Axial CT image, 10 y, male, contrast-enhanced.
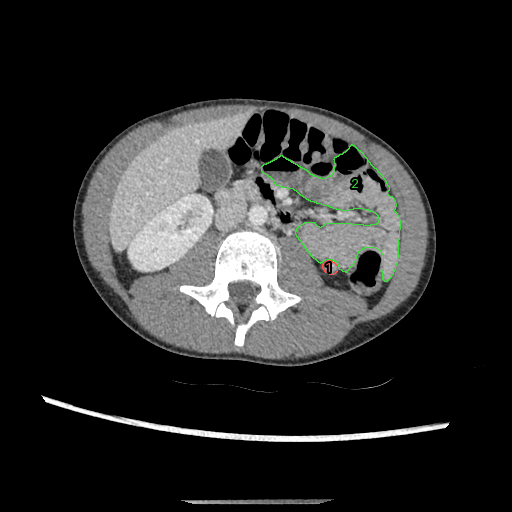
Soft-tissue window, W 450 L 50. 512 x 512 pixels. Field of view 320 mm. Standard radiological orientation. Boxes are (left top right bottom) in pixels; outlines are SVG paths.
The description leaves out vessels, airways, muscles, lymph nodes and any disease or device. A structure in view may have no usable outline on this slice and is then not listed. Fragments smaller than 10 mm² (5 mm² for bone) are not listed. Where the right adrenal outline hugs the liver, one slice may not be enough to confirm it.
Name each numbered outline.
1: left kidney
2: small intestine
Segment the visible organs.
Liver: outline M248 110L250 113L226 148L207 145L200 149L195 166L197 187L150 216L124 248L116 251L110 240L109 214L116 186L131 160L147 144L171 130Z
Right kidney: outline M189 193L201 194L210 201L213 217L207 229L180 258L169 266L149 272L134 268L127 256L128 246L133 237L153 216Z
Gallbladder: outline M207 147H214L221 150L225 154L230 166V177L228 181L223 186L213 190H207L201 187L198 182L197 175V163L200 152Z
Duodenum: outline M253 173H259L268 177L273 183L275 196L278 201L294 212L296 219L290 229L280 231L274 228L266 209L260 203L250 199H234L219 207L214 206L212 194L215 191L232 181L247 178Z
Large intestine: outline M264 108H276L332 136L346 140L349 144L347 148L331 158V173L326 176L316 175L280 153L246 176L234 178L226 150L251 113Z; outline M366 248H373L377 250L382 256L380 288L375 293L370 295H362L355 292L350 287L347 278L348 273L355 263L359 253Z
Small intestine: outline M351 144L383 176L389 186L387 193L396 203L394 210L400 220L398 257L393 274L387 281L382 279L383 255L378 249L365 247L360 250L345 272L331 259L318 262L295 234L296 228L304 222H314L320 227L325 223L375 224L379 219L374 212L362 208L341 210L310 201L292 188L276 185L261 171L263 164L282 155L311 174L324 178L334 170V157Z
Left kidney: (322 260 337 274)
Bones: outline M242 231L259 234L273 244L276 249L277 284L283 291L300 299L278 312L273 319L253 323L245 333L243 344L238 346L234 342L238 326L247 324L253 311L263 305L255 300L261 286L249 279L228 283V298L223 303L231 311L233 323L225 317L208 313L195 298L180 291V286L209 285L215 275V262L222 242L229 235Z
Skin surface: outline M223 98L301 104L334 112L385 142L413 172L431 209L435 255L431 274L420 297L388 329L349 351L303 365L209 359L175 353L155 345L131 329L100 297L82 266L74 239L76 199L90 166L111 141L136 122L185 104Z